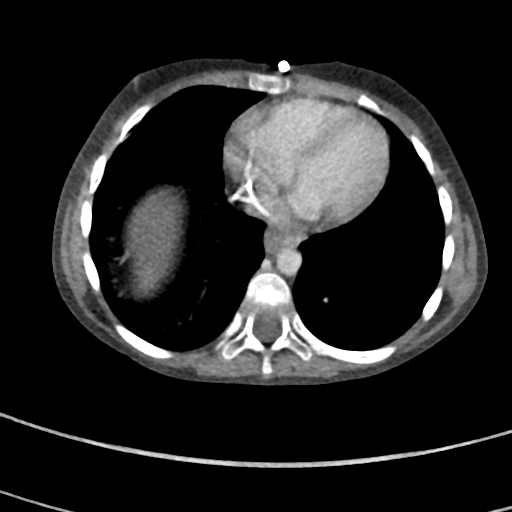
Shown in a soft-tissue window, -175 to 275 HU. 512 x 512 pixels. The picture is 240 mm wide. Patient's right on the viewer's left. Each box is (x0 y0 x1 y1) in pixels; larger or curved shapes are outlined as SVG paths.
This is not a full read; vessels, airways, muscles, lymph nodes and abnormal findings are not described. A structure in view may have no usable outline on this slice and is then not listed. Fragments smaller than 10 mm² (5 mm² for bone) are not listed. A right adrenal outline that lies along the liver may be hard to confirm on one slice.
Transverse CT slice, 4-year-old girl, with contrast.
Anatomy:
The spinal canal is at (253 311 281 342). The right lung is at outline M199 86H219L263 95L232 119L221 140V193L236 212L252 218L261 229L263 256L247 280L243 296L231 318L212 339L196 347L169 349L135 333L107 301L90 249L92 210L106 167L120 145L151 110L175 94Z with a hole M143 175L187 183L193 181L207 189L212 201L220 202L217 209L224 215L219 219L222 226L220 237L228 240L214 260L211 275L215 281L210 284L203 307L178 332L174 326L165 332L161 325L152 328L155 319L150 314L139 321L140 311L120 302L107 281L103 223L109 203L123 183Z; 39.2 cm². Left lung: outline M388 125L394 126L413 147L433 184L443 220L441 266L437 282L419 316L402 333L370 349H345L315 335L298 312L294 286L304 266L301 246L313 236L349 224L377 198L395 163L394 141Z with a hole M329 291L334 296L326 305L321 299Z; 42.1 cm². Heart: outline M288 97L322 99L355 107L375 119L387 136L388 168L376 195L353 218L321 231L303 232L257 217L239 200L224 169V145L232 123L257 104Z; 39.3 cm². The esophagus is at (270 234 288 246). The right nipple region is at (132 73 142 93). Liver: outline M164 189L172 191L180 203L181 217L177 241L163 277L152 290L140 296L128 254L130 221L135 210L143 202Z; 9.0 cm². Bones: (80 201 91 236); (83 253 98 289); (89 155 105 193); outline M117 326L124 328L149 344L167 352L169 356L154 357L144 353L129 343L119 333Z; outline M145 106H147L148 109L119 141L122 132V127L124 124L138 109Z; outline M237 314H239L241 317L240 324L237 329L229 336L228 339L234 341L243 331L248 317L252 315L253 321L251 332L261 344L263 349L256 350L250 347H245L234 356L228 359L224 357L222 353V347L218 345L223 340L224 333L230 327Z; (247 273 289 305); (248 75 291 94); (263 358 271 373); outline M296 315L304 327L314 337L333 348L359 352L388 347L393 348V350L383 359L370 363H356L339 359L328 354L319 353L312 347L310 349L311 355L307 359L303 358L289 346L273 349L272 346L282 334L283 316L287 318L292 333L302 343L308 347L310 345V343L294 327L293 320Z; (358 95 379 111); (412 136 433 173); (423 288 441 319); (438 187 451 222); (443 236 454 268). The skin surface is at outline M202 57L268 63L353 64L391 78L425 106L443 132L469 186L487 254V271L481 293L455 329L411 359L374 375L318 385L260 386L187 381L158 373L109 346L78 321L59 292L52 265L56 209L72 163L104 109L132 78L163 64Z.